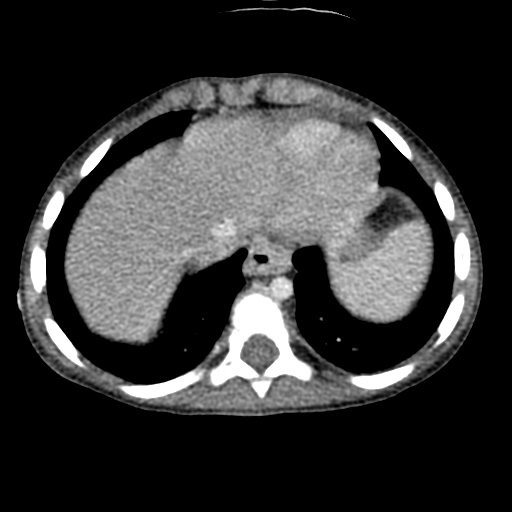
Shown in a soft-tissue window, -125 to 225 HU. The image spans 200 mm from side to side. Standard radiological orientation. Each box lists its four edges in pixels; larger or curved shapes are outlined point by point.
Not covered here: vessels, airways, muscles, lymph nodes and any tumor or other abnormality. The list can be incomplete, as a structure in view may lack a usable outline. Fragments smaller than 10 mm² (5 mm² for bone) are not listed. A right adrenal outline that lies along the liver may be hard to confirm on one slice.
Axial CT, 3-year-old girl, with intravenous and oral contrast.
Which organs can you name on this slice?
Spinal canal, right lung, left lung, heart, esophagus, liver, spleen and stomach.
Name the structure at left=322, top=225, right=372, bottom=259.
Stomach.
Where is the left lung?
Outline (373, 128) (409, 162) (434, 196) (453, 248) (453, 274) (445, 311) (417, 349) (386, 367) (352, 371) (322, 355) (298, 325) (294, 280) (299, 272) (292, 259) (294, 254) (303, 248) (315, 248) (323, 262) (327, 287) (335, 302) (354, 320) (373, 326) (400, 323) (413, 315) (422, 305) (436, 263) (434, 229) (425, 212) (404, 189) (380, 180) (382, 153).
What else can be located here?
Spinal canal: left=243, top=339, right=275, bottom=367
Right lung: outline (170, 112) (187, 114) (183, 129) (131, 155) (92, 188) (69, 225) (61, 257) (65, 289) (85, 329) (105, 342) (139, 349) (155, 344) (166, 333) (170, 309) (187, 280) (236, 257) (237, 291) (223, 327) (207, 352) (192, 367) (173, 377) (163, 381) (138, 382) (96, 364) (66, 334) (50, 303) (46, 255) (54, 223) (82, 181) (121, 140)
Heart: outline (304, 120) (325, 120) (344, 125) (364, 135) (373, 146) (378, 159) (377, 176) (352, 205) (322, 215) (306, 215) (297, 208) (290, 192) (282, 140) (291, 126)
Esophagus: left=247, top=244, right=282, bottom=275
Liver: outline (225, 118) (254, 120) (269, 129) (286, 174) (277, 211) (265, 226) (249, 237) (190, 263) (147, 341) (129, 343) (100, 335) (80, 313) (66, 278) (66, 247) (78, 216) (95, 192) (135, 157) (187, 128)
Spleen: outline (416, 218) (421, 218) (427, 225) (432, 243) (432, 262) (427, 281) (410, 310) (399, 319) (385, 322) (368, 321) (345, 310) (333, 291) (328, 265) (366, 256)
Skeleton: left=30, top=248, right=45, bottom=291; left=42, top=192, right=63, bottom=228; outline (48, 319) (54, 322) (69, 340) (75, 350) (75, 355) (77, 359) (81, 363) (80, 365) (67, 357) (53, 341) (46, 327) (46, 320); left=81, top=140, right=110, bottom=175; outline (187, 374) (201, 375) (199, 378) (193, 380) (181, 389) (162, 396) (144, 398) (131, 395) (124, 389) (125, 386) (145, 386) (160, 384); outline (252, 294) (266, 296) (276, 303) (292, 354) (310, 370) (308, 379) (301, 379) (288, 373) (275, 376) (261, 397) (252, 386) (253, 383) (245, 377) (234, 375) (221, 383) (214, 384) (210, 375) (230, 351) (229, 337) (235, 328) (233, 317) (236, 306) (246, 296) with a hole (258, 332) (271, 338) (280, 352) (278, 358) (260, 374) (239, 357) (243, 342) (252, 333); outline (404, 366) (409, 366) (411, 368) (405, 376) (381, 388) (364, 388) (357, 385) (354, 382) (354, 379) (359, 376) (372, 376); outline (375, 119) (386, 124) (401, 137) (409, 149) (410, 154) (408, 157) (399, 150) (375, 123); left=435, top=184, right=454, bottom=218; left=438, top=295, right=463, bottom=342; left=454, top=234, right=470, bottom=278
Outer skin contour: outline (264, 72) (303, 74) (364, 96) (418, 136) (445, 167) (473, 221) (483, 270) (477, 312) (461, 346) (432, 375) (396, 395) (357, 407) (317, 413) (257, 417) (162, 413) (129, 405) (57, 373) (41, 358) (28, 337) (18, 303) (18, 276) (30, 225) (58, 169) (99, 128) (161, 88) (200, 76) (232, 77)